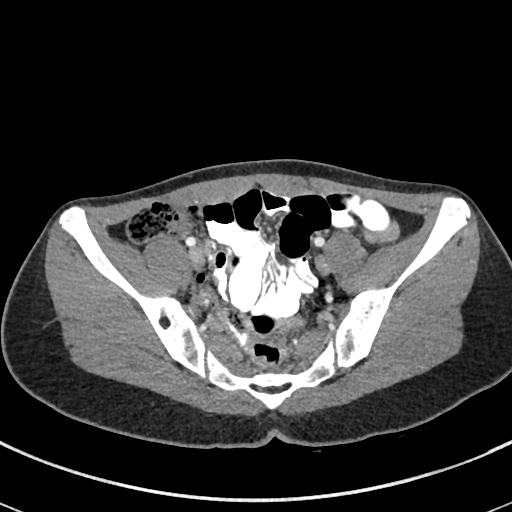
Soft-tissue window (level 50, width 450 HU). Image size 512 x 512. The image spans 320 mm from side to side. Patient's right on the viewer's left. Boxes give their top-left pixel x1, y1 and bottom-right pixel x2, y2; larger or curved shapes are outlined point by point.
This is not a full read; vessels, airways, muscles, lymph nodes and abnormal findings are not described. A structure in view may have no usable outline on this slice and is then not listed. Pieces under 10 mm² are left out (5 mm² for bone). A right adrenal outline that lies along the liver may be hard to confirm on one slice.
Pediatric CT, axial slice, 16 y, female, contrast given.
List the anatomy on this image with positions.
Large intestine: outline [160, 200, 173, 200, 199, 206, 203, 212, 203, 222, 181, 240, 164, 236, 142, 245, 133, 244, 126, 236, 126, 222, 140, 209]; x1=242 y1=315 x2=306 y2=343; outline [391, 218, 396, 221, 399, 227, 400, 236, 397, 240, 384, 245, 374, 245, 365, 240, 361, 228, 362, 224, 370, 231, 383, 232, 389, 226]
Small intestine: outline [253, 188, 281, 196, 333, 192, 359, 194, 378, 201, 387, 211, 389, 222, 381, 231, 372, 230, 363, 223, 353, 228, 330, 227, 314, 231, 309, 237, 307, 261, 318, 280, 317, 289, 301, 295, 299, 309, 292, 317, 277, 319, 265, 313, 246, 317, 241, 323, 247, 338, 245, 353, 212, 313, 212, 296, 195, 284, 194, 275, 208, 268, 217, 250, 224, 250, 229, 257, 234, 254, 230, 246, 210, 237, 203, 205, 231, 201] with a hole [279, 209, 287, 212, 278, 228, 278, 235, 279, 251, 291, 262, 288, 267, 275, 259, 274, 244, 263, 240, 261, 229, 254, 222, 260, 210, 271, 216]
Rectum: x1=248 y1=338 x2=286 y2=371
Skeleton: outline [73, 207, 83, 210, 100, 249, 139, 294, 152, 298, 166, 296, 179, 303, 193, 322, 204, 345, 204, 377, 170, 355, 138, 301, 96, 269, 77, 240, 62, 227, 59, 221, 61, 215]; outline [330, 341, 333, 347, 332, 365, 334, 372, 314, 386, 302, 386, 295, 389, 273, 408, 268, 407, 243, 388, 224, 389, 209, 378, 208, 351, 234, 376, 251, 378, 255, 375, 268, 373, 295, 375, 309, 369, 326, 349] with a hole [287, 381, 291, 382, 292, 386, 276, 394, 256, 392, 248, 386, 250, 383, 261, 386, 280, 385]; outline [445, 198, 461, 199, 467, 204, 470, 214, 465, 218, 466, 223, 395, 289, 367, 355, 347, 367, 339, 366, 336, 333, 348, 314, 352, 301, 363, 291, 388, 288, 397, 281, 427, 241]
Outer skin contour: outline [285, 158, 331, 164, 392, 180, 442, 184, 465, 194, 510, 253, 510, 375, 418, 427, 355, 443, 316, 448, 271, 441, 257, 447, 190, 449, 133, 439, 70, 419, 37, 400, 17, 382, 1, 359, 1, 306, 26, 256, 58, 209, 73, 200, 135, 190, 199, 168]